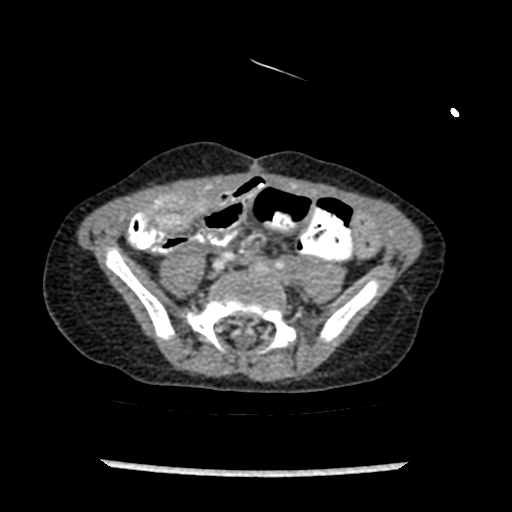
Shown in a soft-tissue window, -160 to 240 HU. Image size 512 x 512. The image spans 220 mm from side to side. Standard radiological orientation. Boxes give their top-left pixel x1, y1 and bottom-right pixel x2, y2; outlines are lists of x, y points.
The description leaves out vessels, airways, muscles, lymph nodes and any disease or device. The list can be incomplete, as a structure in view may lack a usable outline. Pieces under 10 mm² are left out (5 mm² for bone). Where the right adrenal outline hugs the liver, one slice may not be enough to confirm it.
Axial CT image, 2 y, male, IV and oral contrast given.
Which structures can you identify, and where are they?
Small intestine: outline [255, 174, 262, 174, 267, 182, 253, 189, 245, 198, 239, 232, 225, 247, 215, 249, 201, 244, 170, 252, 149, 253, 136, 249, 128, 241, 130, 218, 145, 202, 169, 192]; x1=354 y1=211 x2=380 y2=257
Large intestine: outline [274, 184, 300, 193, 335, 195, 351, 203, 355, 208, 351, 220, 352, 258, 336, 261, 299, 254, 294, 251, 294, 234, 262, 229, 247, 223, 244, 211, 249, 198, 258, 189]
Bones: outline [113, 249, 117, 251, 123, 262, 140, 284, 160, 303, 164, 309, 169, 324, 173, 330, 173, 333, 167, 338, 161, 337, 156, 333, 156, 329, 150, 314, 138, 295, 107, 265, 107, 255]; outline [230, 301, 237, 302, 243, 307, 253, 305, 258, 306, 263, 312, 269, 310, 278, 311, 280, 313, 280, 319, 294, 330, 295, 337, 291, 341, 288, 341, 284, 346, 270, 347, 276, 334, 276, 324, 254, 311, 238, 309, 219, 318, 213, 324, 213, 332, 220, 348, 217, 347, 205, 335, 193, 328, 187, 316, 189, 313, 195, 316, 201, 314, 211, 302, 218, 302, 225, 306, 226, 303]; outline [371, 281, 373, 281, 376, 284, 376, 290, 370, 300, 352, 315, 337, 335, 329, 340, 322, 337, 321, 333, 327, 321, 334, 313, 357, 295]
Skin surface: outline [195, 142, 212, 142, 254, 155, 298, 152, 345, 166, 392, 190, 433, 222, 444, 244, 443, 272, 425, 308, 413, 343, 394, 368, 371, 381, 308, 393, 243, 393, 162, 386, 138, 381, 98, 363, 65, 338, 48, 312, 43, 292, 46, 257, 61, 223, 81, 202, 149, 159]